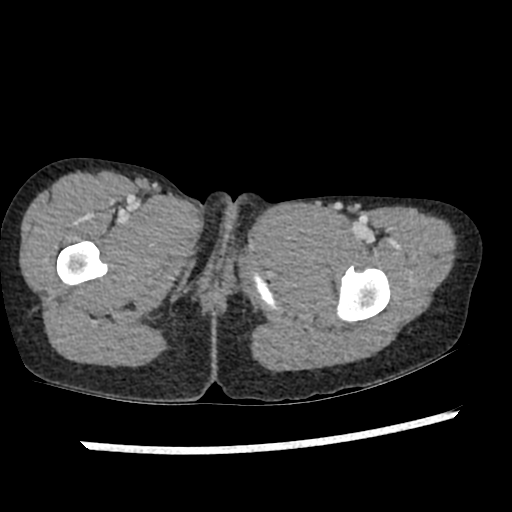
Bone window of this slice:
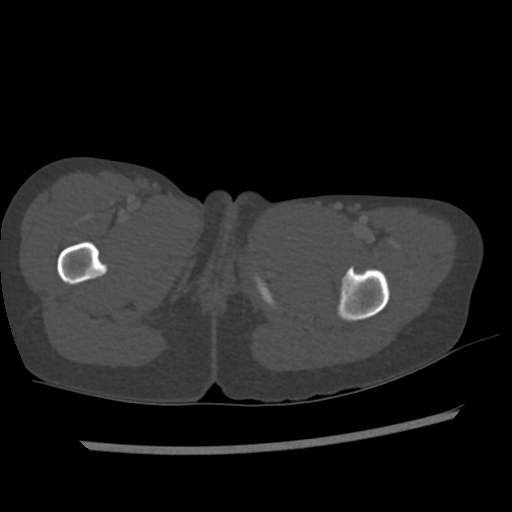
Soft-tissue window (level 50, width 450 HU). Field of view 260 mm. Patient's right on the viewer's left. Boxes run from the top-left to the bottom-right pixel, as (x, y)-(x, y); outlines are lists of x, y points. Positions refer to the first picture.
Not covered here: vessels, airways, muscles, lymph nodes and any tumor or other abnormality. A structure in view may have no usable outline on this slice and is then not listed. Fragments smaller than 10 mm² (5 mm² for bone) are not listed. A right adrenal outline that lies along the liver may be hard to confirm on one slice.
CT, axial slice, female aged 5, contrast-enhanced.
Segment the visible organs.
| Structure | Location |
|---|---|
| Upper right femur | outline (83, 241) (90, 241) (97, 247) (100, 252) (100, 259) (106, 265) (106, 271) (102, 275) (79, 283) (67, 283) (59, 277) (56, 271) (58, 254) (63, 248) |
| Upper left femur | outline (351, 266) (353, 266) (354, 271) (357, 273) (361, 273) (368, 268) (378, 268) (384, 272) (388, 281) (389, 301) (387, 305) (379, 312) (365, 319) (344, 320) (337, 314) (341, 279) (346, 270) |
| Remaining bones | (255, 276)-(274, 306) |
| Body surface (skin) | outline (69, 158) (95, 158) (140, 166) (160, 174) (193, 196) (253, 194) (284, 201) (359, 195) (420, 198) (449, 204) (472, 221) (481, 240) (481, 260) (463, 329) (445, 355) (411, 373) (372, 387) (296, 402) (266, 403) (211, 392) (186, 404) (147, 404) (51, 385) (26, 365) (1, 300) (1, 217) (32, 175) (49, 164) |